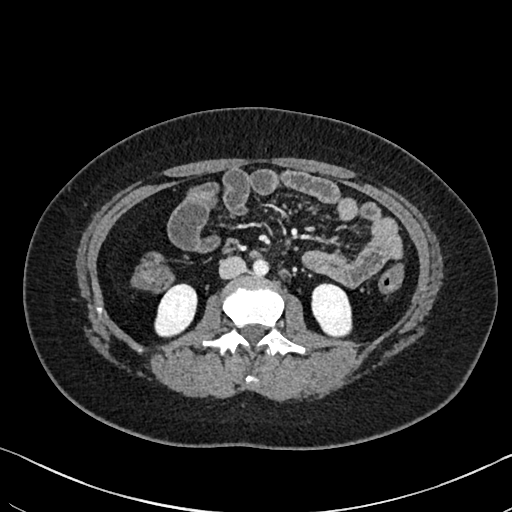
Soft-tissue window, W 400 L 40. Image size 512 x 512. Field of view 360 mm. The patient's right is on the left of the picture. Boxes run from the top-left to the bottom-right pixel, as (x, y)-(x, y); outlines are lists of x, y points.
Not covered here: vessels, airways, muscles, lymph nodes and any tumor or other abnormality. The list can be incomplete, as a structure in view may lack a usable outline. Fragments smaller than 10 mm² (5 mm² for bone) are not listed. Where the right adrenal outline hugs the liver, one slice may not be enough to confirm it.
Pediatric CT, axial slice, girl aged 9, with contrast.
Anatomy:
| Label | Position |
|---|---|
| Vertebral canal | (241, 324)-(263, 345) |
| Duodenum | (250, 250)-(261, 258) |
| Small bowel | outline (211, 182) (218, 184) (218, 198) (217, 202) (210, 209) (208, 219) (199, 236) (202, 238) (215, 234) (220, 237) (221, 243) (217, 248) (207, 253) (181, 250) (168, 237) (168, 218) (175, 207) (184, 199) (187, 190) (191, 186); outline (230, 168) (250, 174) (262, 168) (278, 174) (283, 170) (302, 171) (333, 183) (342, 196) (352, 198) (357, 206) (374, 202) (384, 216) (395, 219) (403, 245) (403, 258) (390, 258) (358, 288) (348, 289) (310, 269) (302, 258) (313, 250) (338, 252) (346, 264) (353, 264) (374, 237) (372, 221) (358, 215) (351, 221) (345, 221) (335, 203) (325, 204) (283, 183) (267, 195) (250, 187) (244, 203) (247, 212) (236, 215) (223, 200) (222, 179); area 47.2 cm² |
| Large bowel | (129, 250)-(175, 294); (377, 263)-(404, 295); area 10.2 cm² |
| Right kidney | (154, 284)-(197, 337); area 8.5 cm² |
| Left kidney | (311, 283)-(352, 337); area 8.9 cm² |
| Bone | outline (233, 330) (239, 334) (248, 344) (244, 345) (239, 343) (233, 351) (229, 348) (226, 348) (222, 352) (219, 346) (204, 345) (203, 343) (204, 341) (212, 342) (218, 340) (222, 336) (228, 334); (223, 288)-(283, 326); outline (273, 329) (288, 341) (304, 348) (304, 351) (302, 353) (297, 351) (287, 351) (282, 354) (277, 350) (273, 354) (271, 352) (269, 353) (269, 346) (267, 344) (259, 345) (258, 343) (264, 336) (267, 335) |
| Body surface (skin) | outline (246, 106) (332, 118) (396, 144) (430, 168) (462, 200) (479, 224) (495, 269) (495, 316) (483, 349) (464, 385) (450, 401) (427, 417) (375, 439) (325, 449) (266, 449) (239, 445) (184, 447) (150, 441) (92, 417) (70, 401) (44, 369) (28, 331) (22, 288) (28, 247) (50, 202) (90, 161) (140, 130) (194, 112) |